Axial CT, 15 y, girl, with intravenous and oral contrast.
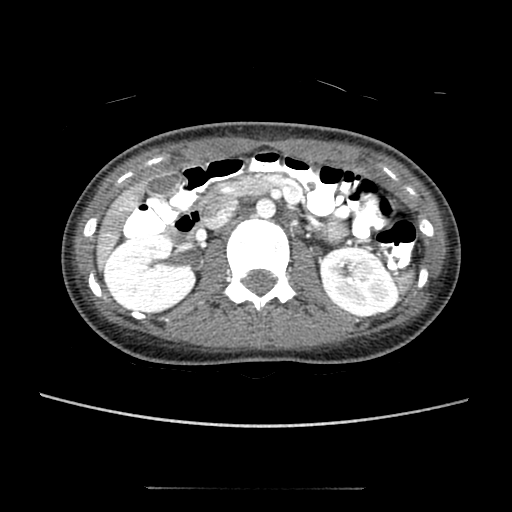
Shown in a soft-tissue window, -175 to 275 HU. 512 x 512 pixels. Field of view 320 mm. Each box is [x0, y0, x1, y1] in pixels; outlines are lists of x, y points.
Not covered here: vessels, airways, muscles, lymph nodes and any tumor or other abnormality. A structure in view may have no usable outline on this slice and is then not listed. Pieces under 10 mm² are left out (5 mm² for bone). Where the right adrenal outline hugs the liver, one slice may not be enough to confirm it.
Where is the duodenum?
Outline 209,190 211,191 211,195 205,200 201,208 200,225 190,240 185,242 177,242 172,236 164,232 181,214 190,208.
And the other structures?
Liver: outline 137,182 142,184 139,199 123,222 113,245 105,257 101,268 99,269 97,264 97,243 104,216 113,202 123,192
Right kidney: outline 148,234 167,237 173,243 167,256 149,262 153,268 164,265 185,266 191,268 195,277 191,289 181,300 154,313 131,309 119,303 108,288 103,273 106,262 116,247 132,238
Large intestine: outline 267,150 345,168 382,185 396,205 395,214 417,226 412,258 415,277 409,291 403,293 400,290 376,240 357,238 348,219 323,220 313,216 298,183 282,174 246,173 212,184 160,231 124,235 127,220 145,198 167,199 179,191 184,182 180,170
Gallbladder: [145, 171, 181, 197]
Pancreas: [229, 178, 271, 193]
Spinal canal: [241, 268, 276, 293]
Left kidney: outline 350,247 371,253 385,267 399,295 392,308 381,313 361,316 343,309 329,297 322,283 321,264 331,251
Small intestine: [321, 221, 349, 243]
Bones: [84, 219, 95, 235]; [89, 275, 101, 295]; [119, 173, 130, 181]; [132, 311, 143, 318]; [149, 158, 159, 163]; outline 253,217 273,223 284,235 289,251 285,273 294,292 283,302 274,297 259,308 249,300 237,303 225,292 232,278 226,253 228,245 236,227 with a hole 257,268 269,270 278,280 261,297 241,283 241,279 250,270; [385, 169, 394, 176]; [418, 270, 427, 286]; [420, 220, 433, 235]
Skin surface: outline 216,122 291,122 340,128 384,142 418,166 449,205 460,241 457,281 436,317 413,339 386,355 341,364 248,361 210,366 168,365 132,357 101,337 80,315 64,282 61,248 70,213 98,172 128,148 170,130